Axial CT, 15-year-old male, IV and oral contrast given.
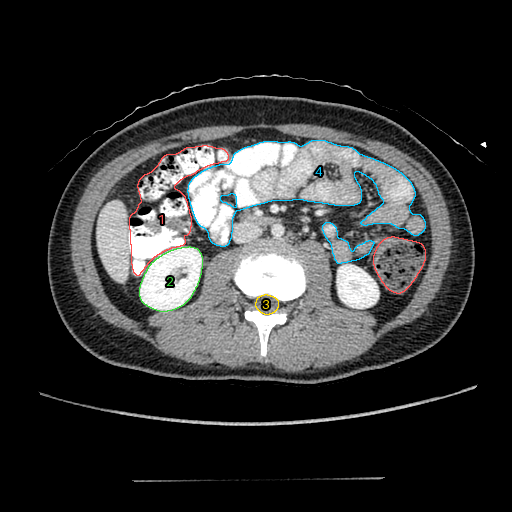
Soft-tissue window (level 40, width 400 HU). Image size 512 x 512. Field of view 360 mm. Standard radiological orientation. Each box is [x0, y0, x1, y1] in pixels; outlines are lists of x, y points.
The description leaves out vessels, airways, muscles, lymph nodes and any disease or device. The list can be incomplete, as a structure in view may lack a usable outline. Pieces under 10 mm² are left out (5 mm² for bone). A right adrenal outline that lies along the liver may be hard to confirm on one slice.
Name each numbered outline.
1: large intestine
2: right kidney
3: spinal canal
4: small intestine
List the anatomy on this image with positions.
[{"structure": "liver", "location": ["[96, 200, 129, 284]"]},
{"structure": "large intestine", "location": ["outline 202,145 224,149 228,159 208,165 184,177 174,186 185,196 191,216 190,231 184,236 185,243 158,254 136,275 131,264 129,217 141,201 137,187 139,179 150,172 164,155", "[373, 236, 425, 293]"]},
{"structure": "right kidney", "location": ["outline 188,246 197,248 202,256 201,274 191,297 183,305 167,311 159,311 144,304 139,296 139,287 151,262 170,250"]},
{"structure": "small intestine", "location": ["outline 311,140 352,147 360,154 401,172 415,191 409,209 423,217 424,230 413,235 390,223 361,224 383,200 373,181 356,171 354,176 361,189 361,200 357,204 334,205 293,199 253,205 235,212 227,245 212,243 207,231 197,223 190,205 187,189 191,179 207,168 228,164 235,152 259,142 290,141 301,146 with a hole 231,193 236,197 235,207 220,199 222,195", "outline 325,222 330,222 336,227 337,236 347,241 352,251 357,245 365,241 373,241 374,243 369,253 356,260 337,263 334,259 331,245 325,237 322,230 322,225"]},
{"structure": "duodenum", "location": ["[246, 217, 278, 227]"]},
{"structure": "spinal canal", "location": ["[255, 294, 278, 314]"]},
{"structure": "left kidney", "location": ["[336, 264, 379, 309]"]},
{"structure": "bones", "location": ["outline 269,254 281,256 290,262 295,262 302,268 305,277 305,287 298,296 288,300 281,300 267,293 251,296 246,294 237,285 235,275 242,261 246,259 253,260 261,255 266,256", "outline 255,310 264,315 285,315 285,321 283,323 276,324 270,330 267,337 265,354 261,353 260,337 256,325 245,317 245,313 247,311"]},
{"structure": "skin surface", "location": ["outline 249,95 294,96 372,110 409,131 449,172 467,208 475,262 469,295 459,317 432,347 388,367 338,381 299,386 232,378 177,379 126,369 98,359 69,332 50,289 48,240 60,198 79,166 112,134 143,116 193,100"]}]